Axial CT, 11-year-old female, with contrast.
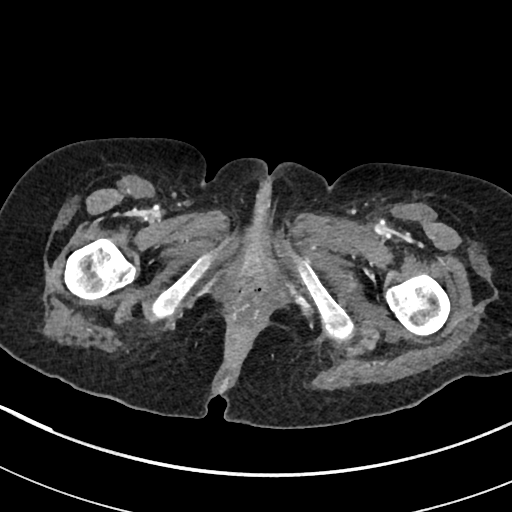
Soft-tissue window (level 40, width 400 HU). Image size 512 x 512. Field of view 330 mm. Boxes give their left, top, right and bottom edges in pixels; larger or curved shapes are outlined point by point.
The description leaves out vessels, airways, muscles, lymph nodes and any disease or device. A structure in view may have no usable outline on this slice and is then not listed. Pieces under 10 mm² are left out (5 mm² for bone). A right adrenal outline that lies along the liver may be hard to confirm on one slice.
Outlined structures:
Right proximal femur: outline (99, 239) (109, 240) (133, 266) (135, 274) (129, 283) (104, 295) (96, 298) (81, 297) (73, 293) (66, 285) (66, 263) (73, 252)
Left proximal femur: outline (419, 275) (427, 275) (432, 278) (442, 288) (449, 300) (449, 312) (446, 320) (440, 328) (429, 334) (417, 334) (406, 328) (397, 318) (387, 301) (387, 292) (390, 288)
Other bones: outline (202, 255) (206, 255) (210, 258) (211, 262) (209, 267) (184, 293) (173, 307) (173, 311) (171, 313) (158, 316) (153, 310) (154, 303) (160, 295) (185, 274) (196, 262) (197, 259); outline (304, 263) (309, 265) (321, 285) (344, 311) (352, 324) (351, 331) (345, 337) (337, 337) (331, 334) (326, 328) (326, 322) (324, 321) (307, 285) (303, 282) (299, 274) (298, 267)
Skin surface: outline (125, 137) (167, 138) (184, 142) (195, 148) (211, 169) (236, 159) (255, 158) (271, 165) (297, 163) (334, 179) (363, 164) (387, 162) (466, 174) (509, 191) (510, 373) (457, 379) (418, 405) (388, 415) (326, 427) (265, 429) (232, 424) (217, 402) (194, 419) (165, 417) (90, 395) (28, 369) (0, 347) (1, 202) (36, 162) (54, 150) (85, 140)